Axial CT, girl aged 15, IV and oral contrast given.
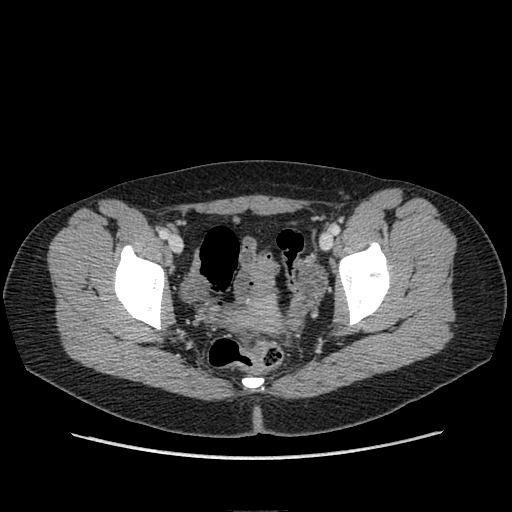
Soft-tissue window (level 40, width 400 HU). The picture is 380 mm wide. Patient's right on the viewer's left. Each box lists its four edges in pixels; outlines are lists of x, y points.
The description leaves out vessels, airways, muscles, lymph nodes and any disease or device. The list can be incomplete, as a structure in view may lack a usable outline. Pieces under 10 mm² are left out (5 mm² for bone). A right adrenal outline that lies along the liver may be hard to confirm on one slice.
Structures:
- Small intestine: outline (248, 234) (256, 239) (258, 252) (266, 250) (276, 258) (279, 265) (275, 274) (277, 290) (271, 294) (240, 298) (237, 296) (237, 285) (241, 270) (243, 243); about 10.4 cm² on this slice
- Large intestine: outline (217, 223) (229, 224) (236, 231) (240, 240) (240, 260) (231, 289) (231, 299) (223, 303) (218, 302) (209, 280) (198, 272) (196, 266) (196, 250) (202, 233) (206, 227); outline (220, 335) (232, 335) (246, 339) (272, 338) (281, 346) (284, 353) (283, 358) (278, 365) (266, 371) (213, 370) (206, 363) (205, 352) (210, 341); outline (284, 226) (297, 227) (303, 233) (304, 237) (304, 253) (294, 274) (295, 282) (303, 293) (306, 302) (305, 317) (303, 319) (302, 329) (299, 333) (292, 333) (290, 330) (292, 305) (290, 285) (283, 262) (274, 242) (276, 232); about 38.4 cm² on this slice
- Uterus and cervix: outline (257, 302) (269, 302) (272, 303) (278, 309) (281, 317) (280, 329) (271, 332) (256, 333) (248, 327) (246, 323) (246, 312) (250, 305); about 5.3 cm² on this slice
- Skeleton: outline (126, 246) (130, 246) (137, 257) (150, 261) (163, 270) (164, 286) (160, 302) (159, 329) (133, 317) (116, 295) (116, 269) (120, 262) (121, 252); outline (244, 378) (262, 378) (263, 381) (257, 387) (251, 388) (247, 387) (242, 382); outline (374, 242) (385, 256) (389, 287) (380, 304) (373, 312) (351, 324) (345, 291) (339, 274) (339, 264) (346, 256) (364, 251) with a hole (374, 271) (380, 273) (381, 276) (372, 278) (369, 275)
- Outer skin contour: outline (236, 160) (281, 160) (352, 170) (416, 184) (462, 205) (491, 241) (508, 288) (499, 332) (486, 360) (461, 377) (387, 415) (346, 429) (299, 437) (264, 434) (197, 437) (162, 431) (97, 409) (32, 373) (18, 349) (2, 296) (10, 266) (30, 231) (53, 212) (112, 186) (193, 166)